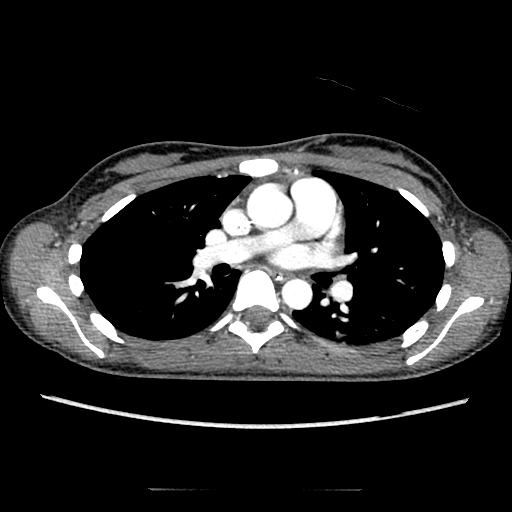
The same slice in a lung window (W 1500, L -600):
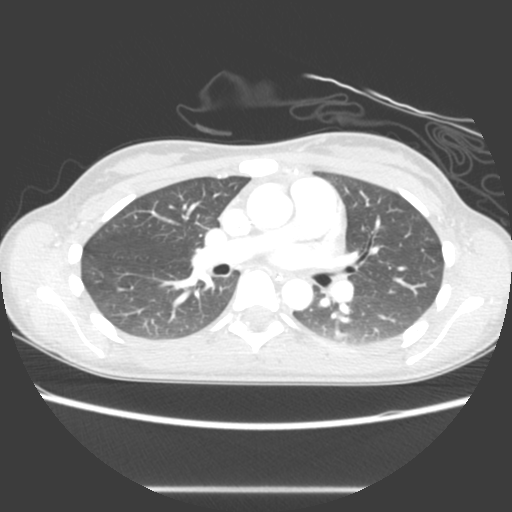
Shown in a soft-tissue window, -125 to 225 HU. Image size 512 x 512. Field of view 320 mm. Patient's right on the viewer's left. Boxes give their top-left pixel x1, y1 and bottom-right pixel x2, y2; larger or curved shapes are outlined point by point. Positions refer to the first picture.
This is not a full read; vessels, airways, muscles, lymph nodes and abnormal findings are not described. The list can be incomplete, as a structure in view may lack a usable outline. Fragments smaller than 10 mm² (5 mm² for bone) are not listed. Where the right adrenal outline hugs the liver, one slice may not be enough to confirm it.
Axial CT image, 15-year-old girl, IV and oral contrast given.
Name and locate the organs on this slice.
Vertebral canal: x1=245 y1=305 x2=270 y2=329
Right lung: outline [208, 173, 239, 173, 251, 179, 224, 211, 220, 226, 206, 236, 204, 246, 194, 258, 194, 265, 199, 270, 226, 263, 240, 271, 231, 303, 208, 328, 180, 340, 151, 342, 125, 335, 86, 297, 78, 272, 84, 240, 94, 228, 142, 192, 174, 179]; area 76.7 cm²
Left lung: outline [326, 172, 356, 178, 397, 193, 430, 224, 439, 239, 443, 258, 439, 289, 432, 303, 399, 333, 374, 337, 367, 333, 360, 335, 341, 331, 337, 325, 332, 329, 324, 326, 315, 329, 295, 317, 296, 312, 306, 309, 314, 301, 317, 288, 321, 294, 317, 304, 321, 308, 333, 308, 329, 316, 336, 324, 348, 324, 352, 320, 350, 303, 354, 297, 354, 285, 345, 268, 352, 266, 356, 269, 360, 256, 356, 250, 346, 249, 346, 208, 335, 187, 322, 176] with a hole [375, 245, 379, 249, 371, 254, 369, 249]; area 50.7 cm²
Esophagus: x1=271 y1=269 x2=291 y2=284
Right breast: outline [155, 142, 188, 143, 204, 151, 207, 156, 131, 175, 113, 183, 81, 203, 81, 193, 89, 176, 103, 160, 127, 148]; area 12.0 cm²
Left breast: outline [343, 134, 375, 136, 409, 148, 435, 170, 441, 182, 442, 192, 437, 192, 428, 183, 401, 169, 379, 161, 309, 151, 312, 146]; area 11.3 cm²
Bone: outline [41, 287, 50, 288, 59, 297, 75, 319, 79, 330, 83, 336, 92, 345, 98, 348, 103, 353, 101, 356, 86, 345, 68, 315, 61, 308, 56, 305, 47, 303, 39, 298, 36, 292]; x1=68 y1=244 x2=81 y2=263; x1=68 y1=275 x2=83 y2=295; outline [92, 314, 98, 314, 107, 320, 111, 324, 116, 335, 121, 341, 115, 341, 102, 333, 92, 322, 90, 317]; outline [129, 195, 132, 195, 133, 198, 128, 203, 108, 219, 104, 220, 102, 218, 104, 214, 114, 204]; outline [228, 315, 231, 317, 231, 323, 235, 321, 241, 322, 244, 324, 246, 329, 250, 333, 263, 333, 273, 322, 279, 322, 282, 325, 283, 329, 278, 334, 264, 342, 257, 351, 253, 351, 251, 346, 243, 338, 229, 329, 230, 325, 228, 323, 224, 324, 218, 329, 215, 330, 213, 328, 218, 322]; x1=233 y1=270 x2=278 y2=311; x1=240 y1=158 x2=277 y2=175; x1=283 y1=315 x2=294 y2=326; x1=400 y1=190 x2=427 y2=214; outline [418, 322, 425, 322, 427, 324, 427, 328, 418, 339, 411, 344, 404, 346, 404, 333, 411, 326]; outline [472, 296, 481, 298, 483, 302, 475, 309, 457, 316, 451, 322, 445, 334, 440, 340, 419, 359, 412, 363, 408, 363, 407, 360, 411, 356, 423, 352, 436, 341, 440, 333, 452, 319, 461, 304]; x1=436 y1=285 x2=450 y2=309; x1=442 y1=242 x2=454 y2=265
Body surface (skin): outline [339, 132, 378, 136, 413, 150, 443, 175, 468, 207, 510, 235, 510, 298, 501, 326, 485, 348, 460, 365, 413, 381, 364, 385, 122, 379, 88, 371, 40, 347, 11, 318, 1, 297, 1, 239, 27, 215, 61, 197, 104, 158, 131, 146, 158, 141, 258, 146]